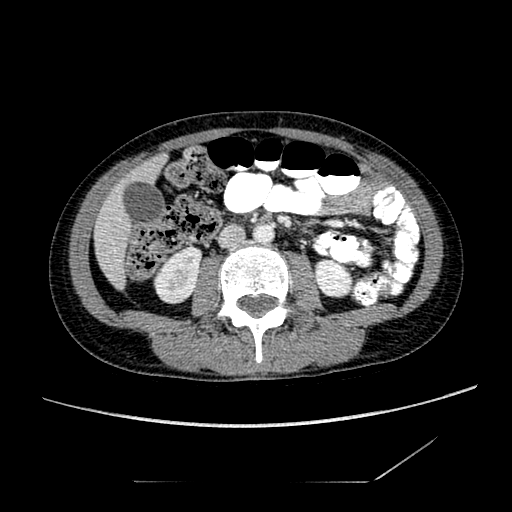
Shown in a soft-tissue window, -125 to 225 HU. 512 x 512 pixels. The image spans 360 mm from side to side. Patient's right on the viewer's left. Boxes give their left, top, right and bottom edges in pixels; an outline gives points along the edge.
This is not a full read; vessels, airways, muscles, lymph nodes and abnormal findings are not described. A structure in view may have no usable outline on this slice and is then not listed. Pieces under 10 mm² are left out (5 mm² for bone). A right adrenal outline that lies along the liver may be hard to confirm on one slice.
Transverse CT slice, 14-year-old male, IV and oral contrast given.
On this slice:
[{"structure": "liver", "location": ["outline (163, 154) (166, 154) (167, 158) (154, 181) (130, 181) (121, 193) (123, 209) (129, 220) (123, 260) (125, 285) (121, 290) (110, 282) (98, 263) (94, 248) (96, 220) (106, 197) (131, 170) (148, 158)"]},
{"structure": "gallbladder", "location": ["left=123, top=182, right=164, bottom=223"]},
{"structure": "small intestine", "location": ["outline (223, 136) (306, 140) (366, 164) (403, 195) (419, 225) (418, 256) (409, 281) (402, 283) (376, 265) (368, 268) (346, 266) (319, 254) (313, 246) (313, 240) (319, 233) (335, 230) (363, 238) (393, 254) (394, 223) (384, 224) (372, 215) (360, 214) (302, 216) (262, 207) (244, 212) (231, 211) (223, 199) (231, 174) (211, 159) (207, 148) (210, 140)"]},
{"structure": "large intestine", "location": ["outline (195, 144) (203, 145) (211, 162) (228, 174) (223, 190) (211, 195) (223, 223) (207, 243) (183, 245) (166, 257) (148, 278) (133, 281) (125, 275) (125, 257) (132, 227) (135, 223) (153, 224) (164, 215) (166, 204) (172, 203) (180, 191) (165, 178) (164, 168) (172, 160) (180, 158) (187, 146)", "left=352, top=270, right=403, bottom=307"]},
{"structure": "right kidney", "location": ["left=154, top=246, right=202, bottom=303"]},
{"structure": "left kidney", "location": ["left=315, top=259, right=351, bottom=297"]},
{"structure": "bones", "location": ["outline (248, 247) (266, 248) (277, 253) (288, 273) (288, 288) (281, 303) (276, 296) (266, 293) (244, 294) (236, 300) (235, 304) (253, 318) (260, 318) (279, 305) (286, 311) (283, 321) (278, 326) (269, 327) (263, 332) (262, 358) (259, 362) (255, 358) (255, 341) (250, 328) (247, 325) (235, 326) (228, 315) (219, 315) (225, 301) (221, 288) (221, 268) (231, 254)"]},
{"structure": "skin surface", "location": ["outline (254, 110) (303, 112) (349, 124) (389, 145) (430, 181) (451, 213) (463, 254) (461, 288) (447, 321) (430, 341) (406, 357) (317, 377) (243, 382) (192, 381) (131, 373) (101, 362) (70, 335) (58, 315) (50, 291) (50, 246) (66, 203) (100, 162) (148, 130) (200, 114)"]}]